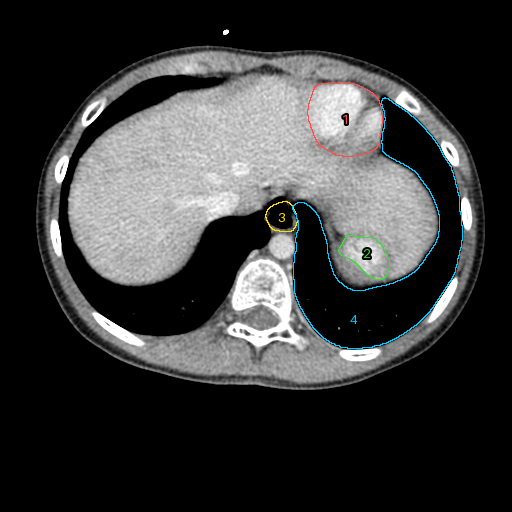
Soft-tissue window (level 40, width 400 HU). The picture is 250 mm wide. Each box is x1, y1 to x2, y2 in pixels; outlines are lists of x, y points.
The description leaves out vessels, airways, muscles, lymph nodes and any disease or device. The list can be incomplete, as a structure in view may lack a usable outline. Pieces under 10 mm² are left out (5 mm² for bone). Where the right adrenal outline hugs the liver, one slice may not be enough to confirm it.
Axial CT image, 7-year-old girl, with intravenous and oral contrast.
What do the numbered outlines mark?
1: heart
2: stomach
3: esophagus
4: left lung
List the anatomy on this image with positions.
[{"structure": "right lung", "location": ["outline [163, 75, 212, 78, 217, 82, 178, 91, 129, 115, 105, 130, 81, 155, 69, 186, 67, 215, 73, 240, 89, 266, 116, 284, 150, 285, 181, 270, 193, 255, 206, 227, 217, 219, 253, 213, 271, 200, 280, 198, 281, 225, 273, 230, 263, 247, 249, 253, 226, 298, 207, 321, 185, 333, 154, 336, 122, 327, 98, 312, 84, 297, 65, 263, 58, 216, 61, 185, 82, 132, 128, 89, 141, 81]"]},
{"structure": "liver", "location": ["outline [250, 74, 288, 75, 315, 82, 307, 93, 305, 122, 313, 142, 331, 158, 360, 159, 376, 154, 399, 164, 419, 180, 435, 208, 438, 223, 429, 247, 416, 266, 399, 277, 393, 276, 395, 255, 383, 238, 363, 230, 339, 231, 317, 201, 308, 197, 277, 195, 255, 211, 218, 215, 210, 219, 188, 260, 171, 275, 146, 283, 128, 283, 106, 279, 97, 272, 75, 239, 69, 215, 72, 185, 87, 146, 106, 130, 166, 98, 181, 92, 221, 86]"]},
{"structure": "spinal canal", "location": ["x1=246 y1=305 x2=274 y2=328"]},
{"structure": "esophagus", "location": ["x1=265 y1=201 x2=297 y2=231"]},
{"structure": "left lung", "location": ["outline [384, 97, 407, 111, 426, 129, 451, 166, 459, 195, 461, 247, 451, 280, 416, 325, 380, 345, 340, 347, 323, 338, 312, 327, 296, 299, 293, 262, 298, 221, 292, 206, 304, 202, 316, 212, 333, 273, 353, 290, 385, 285, 407, 276, 423, 261, 438, 236, 439, 215, 429, 190, 413, 170, 382, 151, 385, 118, 381, 100]"]},
{"structure": "heart", "location": ["outline [340, 82, 357, 84, 372, 92, 379, 100, 382, 125, 379, 143, 372, 151, 353, 156, 335, 155, 320, 146, 313, 135, 307, 109, 314, 87, 321, 83]"]},
{"structure": "spleen", "location": ["x1=334 y1=258 x2=360 y2=285"]},
{"structure": "stomach", "location": ["x1=338 y1=235 x2=389 y2=279"]},
{"structure": "bones", "location": ["x1=50 y1=220 x2=60 y2=255", "x1=54 y1=156 x2=68 y2=182", "x1=82 y1=99 x2=104 y2=125", "outline [95, 313, 101, 315, 132, 334, 139, 339, 142, 342, 142, 344, 131, 344, 115, 336, 98, 323, 93, 315]", "outline [258, 260, 273, 261, 287, 278, 291, 306, 287, 324, 305, 341, 301, 348, 294, 343, 278, 339, 256, 345, 228, 332, 228, 328, 235, 323, 261, 331, 275, 327, 281, 322, 279, 314, 262, 302, 243, 309, 235, 309, 232, 305, 238, 277, 248, 264]", "x1=341 y1=349 x2=379 y2=361", "x1=396 y1=91 x2=419 y2=113", "outline [454, 279, 457, 281, 456, 287, 446, 306, 437, 317, 431, 321, 428, 321, 436, 304]", "x1=441 y1=141 x2=458 y2=165", "x1=461 y1=198 x2=471 y2=228"]},
{"structure": "skin surface", "location": ["outline [199, 45, 267, 51, 321, 50, 358, 58, 411, 84, 455, 127, 469, 149, 481, 187, 484, 244, 479, 271, 467, 301, 450, 327, 431, 346, 391, 369, 348, 385, 325, 389, 279, 389, 204, 383, 136, 367, 91, 343, 70, 322, 52, 290, 38, 246, 36, 202, 46, 159, 80, 105, 111, 76, 160, 52]"]}]